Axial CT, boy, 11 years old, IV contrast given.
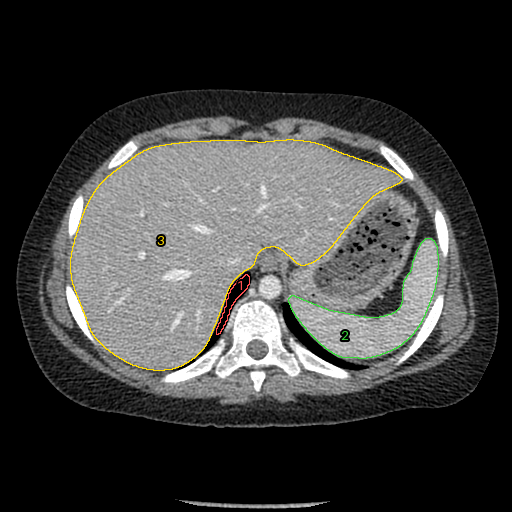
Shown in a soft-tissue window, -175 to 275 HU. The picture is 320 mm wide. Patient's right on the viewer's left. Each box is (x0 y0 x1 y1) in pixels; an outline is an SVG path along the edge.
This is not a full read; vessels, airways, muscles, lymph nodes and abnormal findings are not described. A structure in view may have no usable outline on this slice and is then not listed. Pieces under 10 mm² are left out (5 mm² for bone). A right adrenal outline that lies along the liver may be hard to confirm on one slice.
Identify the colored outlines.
1: right lung
2: spleen
3: liver
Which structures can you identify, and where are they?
Vertebral canal: (248 341 266 357)
Right lung: outline M245 274L249 276V284L231 306L229 314L227 316V320L223 328L220 333L216 334V328L224 311L228 293L236 281Z
Left lung: outline M286 306L291 311L295 321L301 329L325 352L324 356L315 353L288 326L284 318V308Z
Esophagus: (260 256 275 272)
Liver: outline M286 139L325 145L391 170L402 180L374 195L333 245L311 263L300 265L274 246L262 249L254 264L230 285L204 348L183 365L164 370L146 369L132 365L106 349L90 331L70 273L71 251L80 219L98 185L136 154L154 146L190 141L264 142Z
Spleen: outline M425 238H431L437 246L435 289L421 323L398 347L366 358L338 356L321 345L292 311L288 302L291 295L329 310L365 317L394 312L402 301L403 281Z
Stomach: outline M386 190L404 197L415 214L410 251L392 282L370 301L350 309L328 307L294 293L289 286L291 272L323 259L360 212Z
Bone: outline M68 287L71 288L77 299L85 319L87 329L91 336L90 338L79 326L70 310L66 296V289Z; outline M80 197L83 201L82 211L75 231L70 234L68 231L69 215L74 202Z; outline M130 142H132L136 146V149L121 163L110 167L109 164L115 155Z; outline M221 341H223V347L211 367L207 371L183 381H166V377L169 374L192 364L207 352L220 346Z; outline M255 301L263 302L274 312L279 324L281 344L289 354H293L295 358L298 357L291 346V340L343 370L345 377H333L307 369L301 362L298 365L299 371L292 376L278 365L254 363L242 365L225 377L219 376L216 373V367L234 344L236 314L242 305Z with a hole M256 337L268 346L267 354L260 360L253 359L245 350L247 343Z; (250 372 265 390); outline M382 147L391 150L397 155L407 166L413 176L409 178L402 175L384 156L381 150Z; outline M439 296L442 298L443 301L441 312L435 325L421 344L405 359L400 360L413 344L434 302Z; (435 211 448 254)
Body surface (skin): outline M200 88L362 96L398 108L434 137L453 162L469 192L487 243L497 288L499 316L495 343L483 372L465 397L443 407L405 409L330 425L209 427L92 409L65 396L47 379L26 338L18 307L16 271L26 231L50 180L79 135L106 111L149 94Z